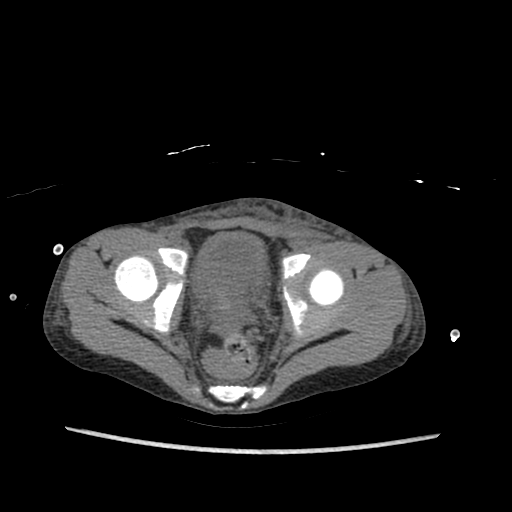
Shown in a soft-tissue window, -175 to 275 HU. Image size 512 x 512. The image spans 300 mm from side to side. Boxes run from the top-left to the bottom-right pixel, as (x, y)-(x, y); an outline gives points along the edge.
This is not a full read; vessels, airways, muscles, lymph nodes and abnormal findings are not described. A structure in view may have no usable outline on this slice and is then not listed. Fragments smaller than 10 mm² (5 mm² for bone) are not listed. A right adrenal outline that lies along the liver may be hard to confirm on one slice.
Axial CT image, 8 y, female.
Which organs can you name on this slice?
Right femoral head, urinary bladder, rectum and left femoral head.
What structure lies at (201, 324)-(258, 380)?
Rectum.
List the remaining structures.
- Right femoral head: (115, 256)-(157, 301); 5.4 cm²
- Urinary bladder: outline (221, 231) (249, 232) (262, 240) (266, 247) (268, 264) (268, 277) (263, 285) (248, 287) (209, 284) (195, 277) (194, 265) (200, 248) (208, 238); 12.3 cm²
- Left femoral head: (310, 269)-(343, 304); 3.3 cm²
- Other bones: outline (180, 282) (182, 287) (171, 312) (169, 322) (167, 324) (167, 330) (161, 331) (156, 329) (154, 327) (155, 309) (153, 306) (155, 300) (169, 283) (177, 284); (158, 248)-(186, 273); (210, 386)-(265, 401); (283, 254)-(309, 276); outline (286, 296) (288, 296) (294, 303) (301, 300) (306, 304) (307, 307) (302, 312) (303, 315) (301, 317) (301, 322) (298, 325) (299, 331) (296, 329) (294, 324)
- Skin surface: outline (239, 198) (269, 198) (294, 206) (352, 232) (390, 258) (413, 283) (423, 309) (425, 332) (413, 354) (388, 373) (359, 385) (318, 393) (258, 413) (211, 415) (165, 401) (113, 377) (77, 367) (50, 344) (42, 320) (44, 306) (56, 268) (72, 245) (110, 226) (139, 223)